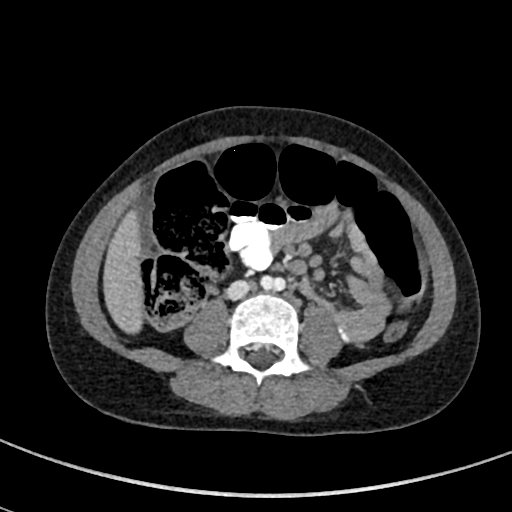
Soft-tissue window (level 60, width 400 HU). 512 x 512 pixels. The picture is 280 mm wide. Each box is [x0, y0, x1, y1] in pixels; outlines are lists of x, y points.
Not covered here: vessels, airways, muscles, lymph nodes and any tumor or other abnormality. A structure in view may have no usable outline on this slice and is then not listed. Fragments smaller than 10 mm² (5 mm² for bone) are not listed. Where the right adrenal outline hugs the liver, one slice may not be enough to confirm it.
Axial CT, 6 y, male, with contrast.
Structures:
Liver: outline 133,208 138,212 142,317 139,329 128,332 118,326 108,310 103,291 103,274 108,249 118,225 123,216. Small intestine at outline 342,157 368,168 377,176 378,189 353,209 352,221 383,275 382,290 393,303 383,331 356,344 346,343 340,337 330,312 299,290 300,280 307,274 315,293 334,306 343,310 354,310 360,306 349,293 345,276 349,273 368,280 352,269 350,260 355,253 344,232 338,237 329,236 332,225 314,237 284,245 262,270 245,266 238,251 231,249 228,241 235,224 229,211 234,200 250,204 275,201 284,206 293,204 305,208 329,205 335,199 337,161. Large intestine: outline 249,142 267,144 277,159 285,146 294,143 331,155 335,160 333,198 322,205 303,205 292,201 284,194 277,173 271,191 258,201 229,196 230,225 225,240 233,263 231,273 214,286 206,302 186,324 160,332 144,315 141,291 142,261 161,252 151,226 154,183 161,173 188,160 203,160 211,171 223,150; outline 380,190 394,194 411,224 423,275 423,291 416,301 402,298 397,287 383,272 354,221 356,209 367,203; [383, 320, 408, 342]. Skeleton at outline 265,296 279,298 294,310 298,325 295,350 299,360 307,368 289,375 267,374 258,383 252,373 237,371 229,364 224,365 214,359 230,348 231,320 239,305 251,298 with a hole 251,341 274,343 284,350 285,356 264,372 259,372 237,354 236,349 240,345. Outer skin contour: outline 229,106 301,108 353,122 393,147 439,199 459,231 473,266 479,294 480,333 475,361 465,384 437,414 405,429 354,435 174,431 135,425 104,415 82,400 65,382 48,344 46,289 54,256 66,229 89,196 146,141 185,118.